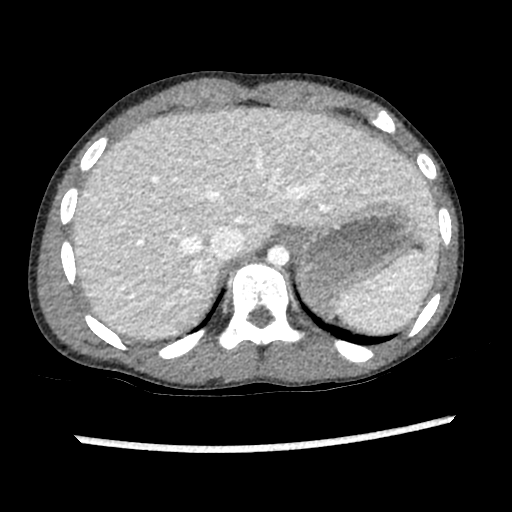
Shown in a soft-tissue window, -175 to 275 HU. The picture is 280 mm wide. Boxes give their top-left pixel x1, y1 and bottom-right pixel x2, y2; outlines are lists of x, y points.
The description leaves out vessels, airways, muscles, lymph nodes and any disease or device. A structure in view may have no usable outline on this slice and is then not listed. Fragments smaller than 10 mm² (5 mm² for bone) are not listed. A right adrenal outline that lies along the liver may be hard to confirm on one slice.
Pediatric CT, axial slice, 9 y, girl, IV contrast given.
Structures:
Spinal canal at outline [257, 307, 264, 307, 274, 315, 274, 320, 264, 328, 258, 328, 246, 321, 248, 313, 253, 308]. Left lung: x1=337 y1=330 x2=375 y2=343. Esophagus at outline [281, 224, 293, 226, 299, 229, 300, 234, 294, 244, 286, 245, 271, 240, 275, 228]. Liver: outline [214, 106, 275, 107, 338, 116, 367, 128, 394, 145, 414, 163, 430, 187, 438, 219, 438, 258, 422, 246, 408, 216, 390, 205, 369, 207, 320, 229, 281, 222, 272, 229, 258, 250, 220, 270, 211, 302, 187, 331, 163, 340, 137, 340, 108, 326, 94, 313, 85, 297, 74, 254, 73, 220, 86, 179, 98, 159, 141, 122, 170, 112]. Spleen: outline [409, 250, 425, 251, 436, 263, 433, 282, 413, 319, 401, 329, 383, 335, 366, 333, 346, 325, 335, 312, 336, 302, 343, 290, 374, 277]. Stomach at outline [380, 207, 402, 213, 416, 231, 420, 246, 404, 249, 374, 274, 345, 286, 333, 305, 333, 317, 321, 316, 306, 303, 298, 287, 298, 249, 312, 232]. Bones: outline [70, 189, 76, 190, 77, 203, 72, 217, 65, 223, 61, 220, 60, 217, 60, 205, 62, 198]; outline [66, 242, 70, 245, 74, 257, 75, 276, 72, 282, 70, 282, 66, 277, 61, 261, 62, 245]; outline [101, 138, 105, 140, 105, 147, 103, 151, 92, 166, 88, 169, 83, 169, 80, 164, 82, 157, 88, 148]; outline [88, 316, 91, 316, 110, 329, 119, 338, 124, 346, 123, 348, 121, 349, 115, 347, 95, 334, 86, 322, 86, 318]; outline [199, 331, 202, 332, 201, 336, 194, 346, 185, 353, 172, 358, 165, 358, 160, 354, 160, 351, 166, 346]; outline [249, 264, 263, 264, 275, 269, 283, 277, 287, 292, 285, 318, 288, 325, 300, 335, 298, 339, 274, 340, 266, 343, 255, 343, 245, 339, 229, 349, 221, 344, 220, 338, 234, 314, 234, 298, 230, 282, 241, 268] with a hole [259, 303, 266, 306, 274, 316, 274, 320, 263, 328, 258, 328, 247, 320, 248, 313]; outline [338, 341, 348, 342, 351, 344, 361, 346, 369, 350, 372, 354, 365, 361, 351, 361, 339, 352, 336, 347, 336, 343]; x1=374 y1=111 x2=394 y2=131; outline [436, 295, 439, 297, 439, 302, 435, 311, 425, 325, 419, 331, 412, 334, 411, 331, 418, 316, 428, 302]; x1=418 y1=154 x2=435 y2=178; outline [442, 209, 447, 211, 451, 221, 451, 236, 447, 243, 443, 240, 439, 227, 438, 215]. Skin surface: outline [200, 71, 307, 73, 344, 80, 382, 97, 429, 142, 442, 160, 459, 202, 463, 222, 463, 265, 451, 311, 425, 346, 401, 363, 355, 381, 304, 387, 255, 384, 182, 390, 83, 365, 63, 355, 46, 339, 32, 312, 28, 267, 36, 218, 54, 172, 91, 125, 121, 98, 158, 80].